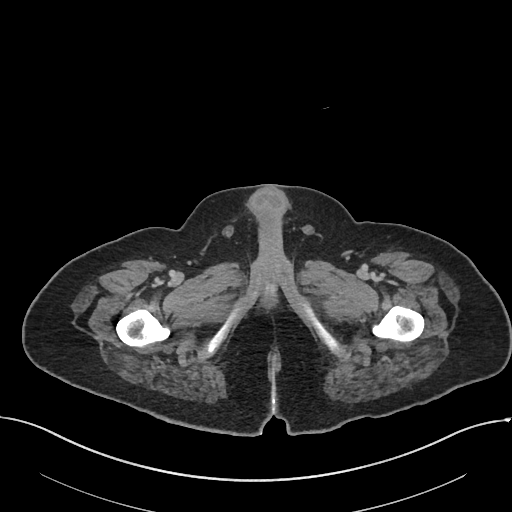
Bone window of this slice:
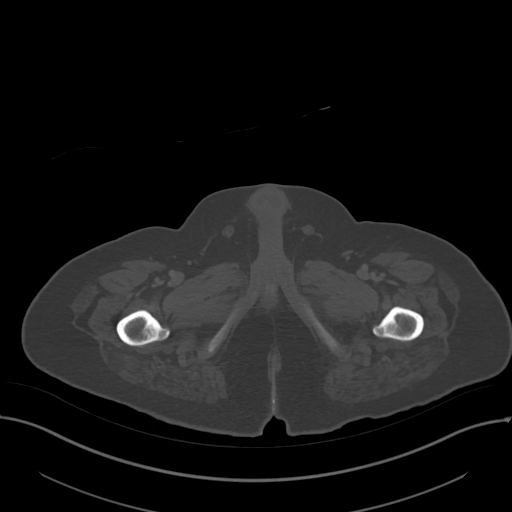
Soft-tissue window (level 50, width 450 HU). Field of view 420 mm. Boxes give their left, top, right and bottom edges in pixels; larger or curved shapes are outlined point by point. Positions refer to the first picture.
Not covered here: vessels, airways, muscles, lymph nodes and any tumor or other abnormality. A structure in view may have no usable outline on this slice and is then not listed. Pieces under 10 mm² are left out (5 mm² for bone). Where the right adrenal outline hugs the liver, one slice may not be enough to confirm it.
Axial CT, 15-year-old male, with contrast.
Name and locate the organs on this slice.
[{"structure": "right proximal femur", "location": ["left=116, top=309, right=171, bottom=346"], "area": "9.8 cm²"},
{"structure": "left proximal femur", "location": ["left=372, top=306, right=424, bottom=342"], "area": "9.4 cm²"},
{"structure": "other bones", "location": ["outline (224, 327) (220, 339) (215, 347) (210, 351) (208, 348) (211, 341)", "outline (316, 322) (333, 340) (334, 345) (330, 345) (328, 343)"]},
{"structure": "skin surface", "location": ["outline (260, 184) (310, 188) (339, 202) (357, 220) (408, 226) (454, 246) (475, 265) (510, 314) (510, 361) (486, 379) (390, 415) (362, 417) (324, 433) (299, 434) (290, 432) (278, 419) (272, 419) (259, 433) (243, 437) (164, 421) (75, 387) (43, 371) (30, 360) (22, 343) (24, 318) (36, 295) (65, 264) (97, 246) (137, 230) (154, 226) (176, 228) (211, 194)"]}]